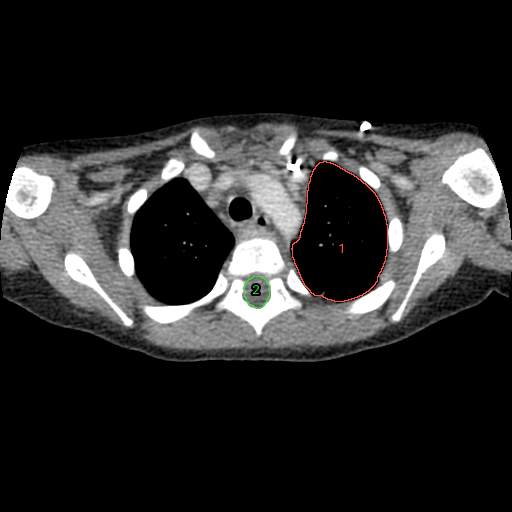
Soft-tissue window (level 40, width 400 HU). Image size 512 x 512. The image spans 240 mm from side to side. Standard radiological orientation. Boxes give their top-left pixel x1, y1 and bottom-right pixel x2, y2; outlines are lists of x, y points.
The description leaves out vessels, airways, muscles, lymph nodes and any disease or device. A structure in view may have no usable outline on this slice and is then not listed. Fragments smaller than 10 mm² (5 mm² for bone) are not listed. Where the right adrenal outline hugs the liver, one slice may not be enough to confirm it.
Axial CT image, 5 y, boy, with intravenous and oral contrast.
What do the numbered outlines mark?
1: left lung
2: spinal canal
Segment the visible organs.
- Spinal canal: x1=244 y1=276 x2=269 y2=308
- Right lung: outline [175, 180, 183, 180, 189, 185, 233, 240, 211, 288, 186, 303, 170, 303, 155, 296, 140, 277, 132, 250, 132, 228, 139, 211, 159, 190]
- Left lung: outline [323, 161, 339, 166, 365, 183, 377, 196, 387, 224, 386, 256, 377, 281, 362, 295, 344, 301, 311, 293, 292, 257, 292, 244, 299, 238, 304, 222, 310, 176, 315, 166]
- Esophagus: x1=235 y1=212 x2=274 y2=239
- Bones: x1=7 y1=167 x2=53 y2=218; outline [69, 254, 75, 254, 83, 260, 101, 289, 110, 300, 131, 320, 131, 323, 129, 325, 127, 325, 123, 321, 110, 304, 92, 287, 85, 283, 75, 280, 69, 275, 65, 268, 65, 259, 66, 256]; x1=119 y1=248 x2=133 y2=275; x1=128 y1=189 x2=146 y2=212; outline [221, 274, 225, 278, 227, 283, 225, 289, 220, 294, 213, 297, 210, 300, 199, 305, 196, 305, 185, 315, 174, 321, 166, 323, 156, 321, 145, 311, 145, 308, 147, 306, 186, 306, 198, 302, 213, 289]; x1=162 y1=159 x2=183 y2=179; x1=191 y1=133 x2=213 y2=157; outline [274, 278, 279, 278, 281, 280, 289, 296, 299, 304, 271, 317, 262, 326, 259, 333, 247, 320, 220, 305, 230, 290, 233, 281, 238, 279, 243, 282, 241, 293, 242, 299, 252, 308, 263, 307, 270, 299, 270, 281]; x1=229 y1=238 x2=283 y2=275; x1=280 y1=138 x2=293 y2=154; x1=288 y1=270 x2=307 y2=293; x1=324 y1=152 x2=336 y2=159; outline [389, 281, 393, 282, 394, 286, 386, 299, 378, 307, 362, 313, 354, 313, 350, 311, 353, 304, 356, 301]; x1=360 y1=167 x2=379 y2=188; x1=388 y1=218 x2=402 y2=251; outline [434, 234, 441, 235, 443, 237, 445, 243, 444, 252, 440, 258, 421, 273, 420, 277, 407, 298, 399, 318, 395, 320, 392, 317, 405, 300, 412, 282, 414, 280, 424, 245, 428, 239]; x1=442 y1=148 x2=500 y2=208
- Skin surface: outline [259, 112, 394, 123, 458, 122, 473, 128, 491, 156, 510, 208, 510, 289, 394, 343, 322, 361, 159, 359, 50, 323, 1, 294, 1, 206, 18, 162, 30, 147, 55, 140, 137, 133, 208, 116]